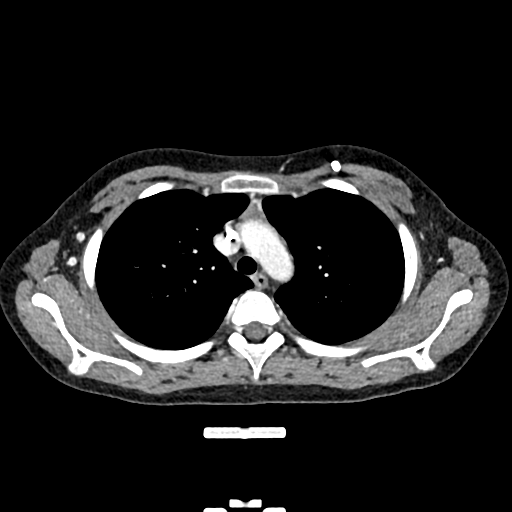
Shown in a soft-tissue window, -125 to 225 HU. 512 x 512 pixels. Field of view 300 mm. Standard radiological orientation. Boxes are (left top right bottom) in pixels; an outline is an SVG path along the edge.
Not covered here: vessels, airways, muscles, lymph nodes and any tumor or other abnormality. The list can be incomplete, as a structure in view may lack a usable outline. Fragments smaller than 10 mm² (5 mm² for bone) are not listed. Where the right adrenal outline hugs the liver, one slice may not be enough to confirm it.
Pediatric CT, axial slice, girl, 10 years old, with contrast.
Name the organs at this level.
Right lung, thymus, spinal canal, esophagus and left lung.
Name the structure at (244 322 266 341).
Spinal canal.
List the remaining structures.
- Right lung: outline M170 190H191L204 197L244 194L248 199L246 207L226 221L211 242L235 272L248 278L252 285L232 299L218 327L209 337L183 349L153 347L130 336L109 314L96 285L100 246L113 223L136 201Z; 62.2 cm²
- Thymus: (241 203 263 219)
- Esophagus: (251 274 268 289)
- Left lung: outline M317 190H338L372 204L395 229L403 253V282L391 312L370 331L340 343H323L305 335L274 297L281 287L294 279L296 262L286 238L266 214L267 198L289 196L297 200Z; 53.5 cm²
- Bones: outline M36 293L45 294L57 304L65 328L79 344L94 352L131 362L141 369V373L139 375L125 366L104 360H94L83 373H76L72 371L69 368L73 359L72 349L55 324L53 316L46 309L36 306L31 302L32 296Z; outline M98 230L101 231V240L99 243L95 261L93 282L90 286L86 281L84 275L83 259L89 241Z; outline M115 334L134 344L158 351L185 350L207 342H210L211 345L204 353L181 362H155L141 357L126 348L120 343Z; (140 183 171 197); (222 175 277 192); outline M234 332H237L241 335L248 344H263L274 332L279 333L283 337V342L265 359L261 365L256 378L254 377V369L249 361L232 347L228 341L229 337Z; (229 291 279 326); outline M299 338L329 347L360 349L350 355L339 357L316 355L310 353L302 347L298 342Z; (324 179 357 193); outline M464 289H468L472 293L471 299L467 303L459 305L451 312L445 325L429 345L428 356L433 363L432 367L421 369L409 356L393 357L378 361L367 367L362 364V362L368 358L402 350L421 343L440 324L450 297L456 292Z; outline M400 225H403L409 232L413 240L417 256L416 276L413 286L405 299L404 290L406 266L404 249L399 231Z
- Skin surface: outline M328 144L363 146L400 162L456 216L482 234L495 247L510 271V298L473 354L444 381L352 403L146 405L89 393L59 381L38 364L1 316V260L109 162L148 148H185L218 155H283Z